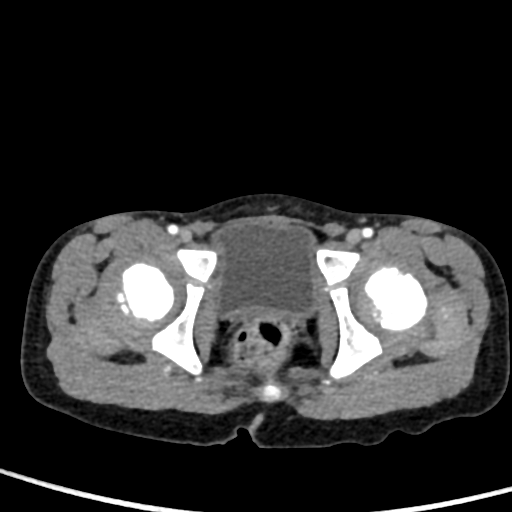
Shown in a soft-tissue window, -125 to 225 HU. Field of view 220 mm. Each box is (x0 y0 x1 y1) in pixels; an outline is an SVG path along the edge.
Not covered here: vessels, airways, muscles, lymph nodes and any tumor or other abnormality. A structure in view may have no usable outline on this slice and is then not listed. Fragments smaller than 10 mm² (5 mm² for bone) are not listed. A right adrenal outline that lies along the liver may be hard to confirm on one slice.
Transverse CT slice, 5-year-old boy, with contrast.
Anatomy:
Bladder: outline M257 221L297 226L311 236L315 305L309 314L291 315L264 310H242L228 315L219 312L217 288L223 252L214 238L222 228Z
Rectum: outline M262 316L278 318L285 322L291 330V342L285 363L277 371L267 376H258L237 369L230 364L228 358V344L236 330L246 320Z
Head of the right femur: (117 264 173 320)
Head of the left femur: outline M387 267H395L401 273L412 276L419 283L426 297L427 309L423 317L417 323L403 329H388L377 324L372 317L374 305L366 293V283L372 275Z
Remaining bones: outline M188 284L203 288L192 326V344L201 365L198 373L187 370L167 356L153 349L152 346L154 336L171 324L184 310L187 301Z; (177 250 216 282); (317 249 359 285); outline M341 287L347 290L349 308L354 319L366 331L377 338L381 352L351 373L336 378L330 373V370L340 348V326L330 291Z
Body surface (skin): outline M257 193L286 194L359 212L420 216L448 224L475 238L493 257L510 287V388L493 406L477 415L370 445L320 449H271L245 439L214 446L165 443L88 425L58 413L34 398L21 371L24 313L34 272L57 238L81 223L109 214L136 210H192Z